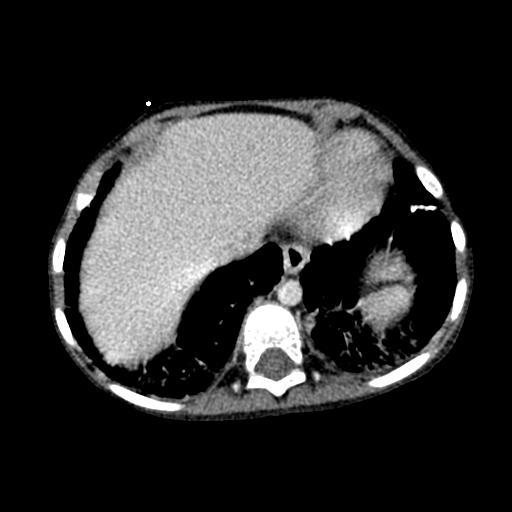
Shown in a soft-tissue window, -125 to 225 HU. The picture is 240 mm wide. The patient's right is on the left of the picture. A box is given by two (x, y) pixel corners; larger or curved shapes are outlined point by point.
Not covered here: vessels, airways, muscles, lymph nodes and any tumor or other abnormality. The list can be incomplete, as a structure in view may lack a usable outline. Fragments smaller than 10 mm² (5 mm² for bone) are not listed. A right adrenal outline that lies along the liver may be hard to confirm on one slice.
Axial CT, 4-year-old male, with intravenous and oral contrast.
Outlined structures:
Right lung: outline (87, 215) (92, 218) (91, 227) (81, 246) (79, 260) (75, 267) (66, 270) (64, 266) (64, 259) (66, 257) (66, 250) (68, 248) (70, 237) (74, 231) (75, 226) (81, 219); (66, 272)-(77, 302); outline (71, 315) (77, 315) (79, 317) (83, 326) (83, 330) (89, 339) (89, 344) (95, 351) (96, 358) (90, 356) (76, 338) (68, 322) (68, 319); (94, 176)-(111, 206); outline (266, 245) (277, 247) (281, 253) (279, 278) (272, 281) (258, 276) (247, 277) (246, 285) (230, 291) (234, 298) (227, 304) (229, 308) (233, 310) (241, 306) (239, 327) (231, 350) (204, 390) (182, 397) (159, 396) (139, 386) (125, 385) (111, 376) (110, 368) (136, 370) (164, 352) (180, 349) (178, 338) (188, 321) (188, 311) (203, 299) (202, 289) (206, 281) (231, 265) (245, 262) with a hole (203, 315) (210, 321) (223, 317) (224, 323) (213, 328) (203, 324) (189, 325) (192, 317)
Liver: outline (228, 113) (277, 114) (308, 126) (315, 137) (318, 152) (313, 186) (274, 214) (257, 248) (216, 265) (200, 280) (185, 300) (173, 337) (166, 344) (136, 362) (110, 361) (94, 341) (80, 305) (82, 264) (104, 204) (136, 149) (149, 137) (184, 120); (366, 250)-(409, 282)
Spinal canal: (259, 349)-(290, 379)
Heart: outline (350, 125) (374, 131) (392, 151) (389, 184) (376, 214) (351, 234) (331, 242) (310, 239) (281, 225) (281, 218) (320, 183) (321, 150) (325, 141) (339, 128)
Esophagus: (285, 243)-(305, 270)
Left lung: outline (397, 159) (405, 163) (434, 200) (433, 203) (408, 203) (408, 212) (440, 212) (453, 243) (453, 295) (445, 316) (432, 332) (420, 324) (426, 317) (416, 312) (421, 283) (419, 271) (407, 249) (395, 240) (395, 226) (388, 226) (373, 243) (360, 245) (357, 263) (341, 264) (351, 284) (353, 300) (350, 303) (341, 297) (327, 306) (322, 298) (309, 308) (304, 301) (305, 287) (301, 278) (314, 252) (325, 247) (333, 250) (338, 245) (351, 245) (381, 216) (388, 200) (398, 194) (394, 176)
Spleen: (364, 283)-(411, 327)
Skeleton: (53, 240)-(64, 271); (56, 309)-(73, 344); (77, 194)-(91, 209); outline (112, 385) (117, 385) (136, 394) (159, 402) (177, 404) (179, 407) (177, 409) (168, 410) (139, 405) (117, 394) (110, 387); outline (267, 304) (279, 306) (291, 315) (297, 326) (300, 341) (301, 359) (299, 362) (292, 359) (283, 349) (274, 345) (267, 347) (253, 366) (254, 375) (276, 382) (294, 371) (303, 373) (303, 381) (290, 385) (279, 395) (265, 387) (248, 387) (252, 373) (246, 365) (245, 326) (249, 315) (256, 308); outline (426, 353) (429, 355) (426, 360) (415, 370) (400, 379) (382, 386) (374, 386) (370, 384) (370, 382) (374, 379) (384, 376) (414, 358); (418, 167)-(441, 196); (451, 280)-(466, 319); (452, 222)-(464, 250)
Outer skin contour: outline (289, 96) (335, 96) (377, 110) (405, 134) (441, 180) (465, 230) (472, 264) (467, 307) (453, 344) (440, 361) (413, 381) (375, 397) (323, 411) (233, 421) (187, 421) (151, 415) (118, 401) (97, 386) (74, 359) (60, 335) (52, 310) (51, 247) (78, 180) (114, 136) (156, 106) (181, 100)